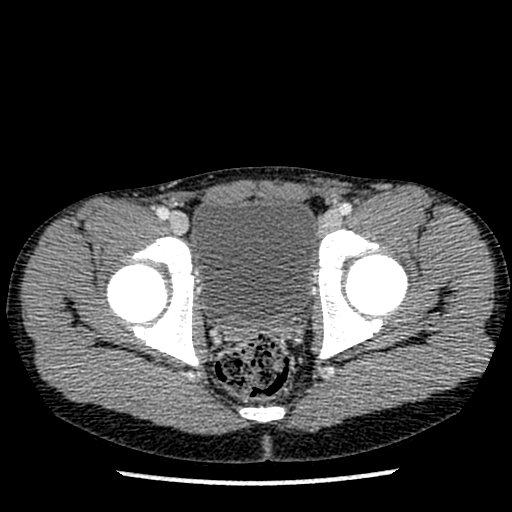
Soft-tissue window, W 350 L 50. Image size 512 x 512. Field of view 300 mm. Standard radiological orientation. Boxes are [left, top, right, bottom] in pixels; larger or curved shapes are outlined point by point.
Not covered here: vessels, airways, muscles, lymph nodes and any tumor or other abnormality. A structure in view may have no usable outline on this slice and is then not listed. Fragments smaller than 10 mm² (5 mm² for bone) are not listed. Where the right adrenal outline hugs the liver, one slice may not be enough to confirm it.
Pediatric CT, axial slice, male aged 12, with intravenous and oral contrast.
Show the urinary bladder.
Outline 252,201 298,203 313,214 312,293 305,321 281,326 249,326 218,321 206,314 193,248 194,213 200,204; about 48.1 cm² on this slice.
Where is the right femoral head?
Outline 131,265 142,265 154,270 160,276 165,290 165,301 162,308 154,316 143,321 132,321 121,317 108,300 108,287 113,276 122,268; about 9.0 cm² on this slice.
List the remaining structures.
Rectum: outline 256,331 269,332 283,341 295,361 295,373 289,387 281,397 266,403 235,399 221,391 210,375 210,360 218,346 232,338; about 16.9 cm² on this slice
Left femoral head: outline 374,254 395,261 406,276 406,290 401,302 394,309 382,314 371,314 361,310 350,300 347,294 348,274 353,265 361,258; about 9.9 cm² on this slice
Other bones: outline 163,237 178,239 189,251 190,273 193,277 191,339 197,359 194,365 148,345 134,333 133,329 135,326 154,325 165,314 172,300 172,277 168,266 161,261 135,257; [241, 407, 283, 421]; outline 337,230 351,231 369,244 377,245 376,249 368,247 363,253 347,256 343,260 340,267 340,291 346,303 355,312 366,321 380,320 381,325 370,337 323,358 320,356 324,338 318,281 320,246 327,235
Outer skin contour: outline 247,166 294,166 364,178 416,182 455,198 487,224 510,266 510,298 489,360 467,399 449,420 405,443 344,461 317,465 203,467 163,461 114,447 75,430 52,410 20,355 6,305 12,268 26,240 52,215 92,194